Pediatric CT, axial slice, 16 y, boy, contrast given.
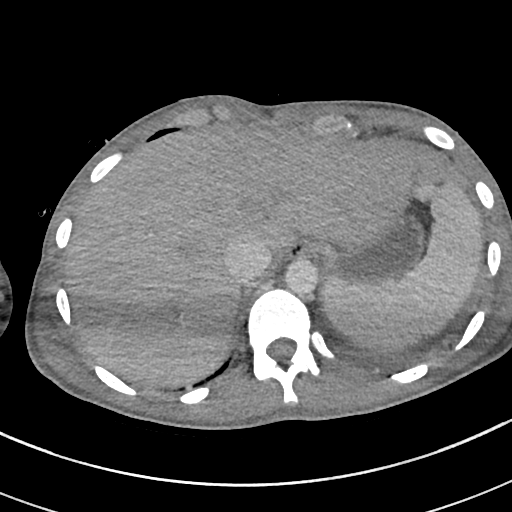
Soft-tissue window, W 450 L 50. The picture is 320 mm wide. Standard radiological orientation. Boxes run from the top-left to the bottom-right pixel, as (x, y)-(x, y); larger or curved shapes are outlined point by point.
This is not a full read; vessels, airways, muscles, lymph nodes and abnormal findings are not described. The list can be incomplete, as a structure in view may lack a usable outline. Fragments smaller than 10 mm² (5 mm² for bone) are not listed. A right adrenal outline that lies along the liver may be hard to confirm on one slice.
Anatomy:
- Liver: outline (214, 128) (292, 131) (336, 140) (391, 138) (415, 142) (444, 154) (465, 177) (467, 185) (462, 188) (444, 182) (412, 188) (403, 211) (365, 242) (352, 248) (319, 238) (299, 238) (283, 245) (256, 277) (242, 284) (231, 347) (214, 371) (173, 388) (133, 383) (107, 369) (94, 357) (74, 318) (66, 287) (66, 262) (74, 225) (93, 191) (131, 153) (169, 134)
- Spinal canal: (270, 337)-(292, 361)
- Esophagus: (281, 241)-(314, 262)
- Spleen: outline (443, 184) (452, 184) (462, 190) (481, 222) (481, 259) (467, 297) (438, 333) (415, 346) (387, 353) (358, 346) (327, 317) (321, 302) (324, 279) (378, 286) (411, 271) (427, 253) (434, 222) (431, 201) (419, 199) (412, 190)
- Stomach: outline (406, 214) (419, 221) (424, 236) (421, 256) (409, 270) (393, 279) (376, 284) (339, 279) (324, 273) (322, 264) (326, 258) (338, 252) (359, 248)
- Bones: (56, 219)-(71, 247); (56, 289)-(70, 323); outline (115, 154) (118, 154) (121, 157) (117, 163) (103, 177) (93, 182) (91, 180) (91, 173) (94, 168) (101, 161); outline (96, 366) (102, 367) (114, 375) (131, 388) (135, 393) (132, 395) (126, 394) (110, 387) (100, 379) (95, 370); (180, 387)-(208, 404); outline (277, 289) (289, 292) (304, 305) (309, 319) (308, 348) (319, 370) (316, 375) (308, 369) (299, 371) (294, 376) (291, 387) (297, 401) (284, 401) (284, 389) (277, 379) (270, 377) (260, 380) (254, 373) (254, 349) (250, 343) (249, 333) (250, 311) (263, 294) with a hole (280, 336) (289, 337) (297, 343) (291, 359) (293, 363) (286, 372) (277, 367) (275, 361) (265, 352) (267, 345); outline (315, 332) (317, 332) (322, 337) (325, 346) (332, 354) (332, 357) (328, 357) (322, 354) (317, 349) (312, 340) (312, 334); outline (422, 364) (425, 364) (427, 366) (427, 370) (421, 377) (417, 379) (410, 382) (402, 383) (392, 378) (394, 374) (397, 374); (424, 127)-(453, 149); outline (479, 311) (483, 312) (484, 314) (483, 321) (479, 329) (465, 344) (460, 348) (456, 349) (456, 346) (462, 339) (472, 318); (476, 182)-(493, 208); (488, 242)-(500, 274)
- Skin surface: (1, 268)-(14, 331); outline (212, 94) (262, 104) (315, 100) (391, 102) (427, 112) (452, 128) (485, 165) (510, 206) (510, 351) (450, 385) (383, 411) (323, 421) (293, 419) (243, 429) (181, 429) (139, 421) (80, 400) (41, 373) (26, 345) (24, 311) (55, 206) (95, 152) (124, 128) (178, 100)